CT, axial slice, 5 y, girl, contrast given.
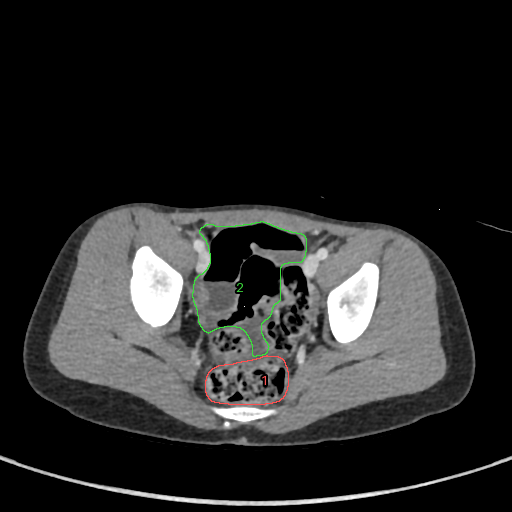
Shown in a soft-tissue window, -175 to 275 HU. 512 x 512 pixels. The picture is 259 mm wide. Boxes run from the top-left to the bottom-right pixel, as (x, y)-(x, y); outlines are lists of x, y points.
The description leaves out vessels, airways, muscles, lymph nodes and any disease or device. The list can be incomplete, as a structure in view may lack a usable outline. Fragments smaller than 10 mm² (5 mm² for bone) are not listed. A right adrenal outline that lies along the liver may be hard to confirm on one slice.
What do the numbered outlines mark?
1: rectum
2: small bowel
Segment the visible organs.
- Small bowel: outline (260, 221) (303, 234) (306, 251) (301, 262) (281, 266) (280, 300) (261, 324) (261, 332) (269, 346) (265, 354) (253, 356) (251, 342) (239, 327) (225, 326) (208, 333) (202, 329) (192, 292) (195, 278) (210, 262) (208, 246) (199, 233) (200, 228) (206, 224) (234, 226); area 24.0 cm²
- Large bowel: (208, 328)-(250, 362); outline (290, 264) (300, 264) (303, 268) (311, 295) (312, 317) (309, 328) (298, 337) (294, 351) (288, 355) (279, 355) (269, 351) (270, 344) (264, 336) (262, 327) (272, 317) (274, 308) (282, 301) (282, 269); area 10.5 cm²
- Rectum: outline (266, 355) (282, 358) (287, 367) (288, 386) (285, 395) (279, 401) (265, 404) (228, 404) (214, 402) (208, 398) (205, 392) (205, 380) (212, 368); area 8.8 cm²
- Bone: outline (144, 246) (150, 248) (182, 279) (179, 299) (172, 316) (167, 322) (158, 326) (152, 326) (140, 317) (134, 307) (130, 292) (132, 264) (136, 253); (216, 408)-(270, 421); outline (366, 263) (374, 264) (378, 272) (377, 294) (373, 311) (365, 329) (353, 340) (343, 343) (334, 336) (330, 328) (328, 297) (335, 288)
- Body surface (skin): outline (131, 203) (180, 207) (282, 206) (343, 220) (382, 223) (411, 234) (443, 262) (459, 294) (474, 349) (474, 373) (467, 393) (456, 405) (441, 413) (381, 435) (284, 449) (249, 449) (231, 445) (203, 447) (145, 440) (90, 423) (56, 406) (42, 397) (26, 376) (24, 340) (32, 312) (50, 269) (70, 235) (92, 216)